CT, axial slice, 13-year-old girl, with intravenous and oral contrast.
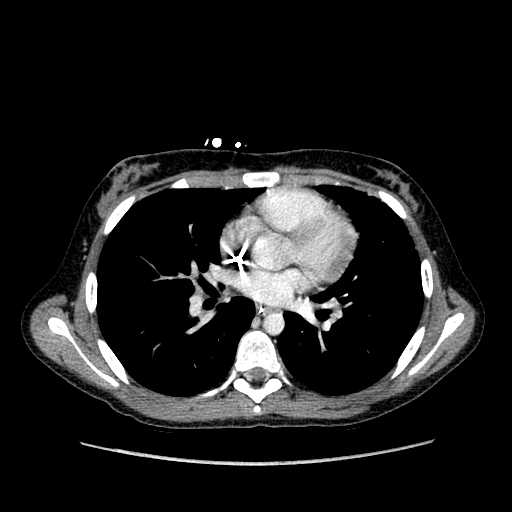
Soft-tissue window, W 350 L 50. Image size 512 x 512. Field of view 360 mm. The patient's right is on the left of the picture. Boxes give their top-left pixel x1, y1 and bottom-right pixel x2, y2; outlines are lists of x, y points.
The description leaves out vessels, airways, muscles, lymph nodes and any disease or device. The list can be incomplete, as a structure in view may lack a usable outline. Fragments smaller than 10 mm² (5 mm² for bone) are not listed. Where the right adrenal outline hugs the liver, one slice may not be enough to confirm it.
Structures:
[{"structure": "vertebral canal", "location": ["x1=248 y1=367 x2=266 y2=382"]},
{"structure": "right lung", "location": ["outline [188, 188, 258, 188, 261, 191, 242, 203, 223, 225, 218, 240, 217, 263, 210, 262, 202, 271, 192, 260, 188, 273, 179, 271, 174, 276, 163, 277, 186, 279, 193, 286, 187, 314, 194, 323, 185, 332, 189, 335, 198, 331, 215, 316, 219, 304, 238, 296, 253, 303, 254, 314, 237, 343, 228, 371, 218, 382, 197, 393, 168, 395, 138, 382, 102, 334, 97, 311, 97, 270, 106, 240, 134, 204, 163, 190]", "outline [201, 279, 209, 283, 217, 292, 215, 297, 215, 303, 213, 307, 210, 309, 207, 309, 204, 306, 204, 302, 209, 296, 200, 284]"]},
{"structure": "left lung", "location": ["outline [321, 186, 350, 188, 386, 205, 402, 222, 419, 260, 423, 300, 419, 319, 409, 340, 384, 374, 350, 393, 323, 393, 307, 386, 291, 373, 278, 348, 278, 338, 286, 326, 284, 315, 291, 312, 315, 329, 319, 353, 328, 352, 322, 334, 328, 332, 344, 315, 344, 310, 353, 304, 352, 301, 342, 301, 347, 292, 323, 301, 314, 299, 345, 273, 355, 257, 361, 235, 349, 207, 320, 191]", "x1=317 y1=310 x2=328 y2=319"]},
{"structure": "heart", "location": ["outline [287, 186, 313, 190, 340, 206, 354, 225, 355, 250, 343, 273, 318, 291, 287, 299, 256, 297, 238, 289, 228, 277, 219, 250, 221, 233, 232, 216, 252, 200, 275, 188]"]},
{"structure": "esophagus", "location": ["x1=256 y1=304 x2=268 y2=316"]},
{"structure": "right breast", "location": ["outline [167, 151, 185, 152, 189, 159, 177, 171, 119, 195, 109, 204, 98, 221, 91, 223, 86, 220, 84, 207, 88, 199, 117, 163, 133, 156]"]},
{"structure": "left breast", "location": ["outline [356, 155, 386, 160, 406, 172, 424, 192, 429, 205, 428, 216, 424, 219, 419, 218, 407, 203, 391, 188, 356, 172, 346, 162, 347, 157]"]},
{"structure": "bone", "location": ["outline [52, 317, 60, 319, 66, 325, 73, 341, 79, 348, 81, 353, 98, 370, 113, 378, 117, 382, 116, 386, 112, 385, 93, 370, 76, 349, 74, 344, 68, 338, 61, 334, 54, 333, 50, 329, 48, 325, 48, 320]", "x1=85 y1=274 x2=96 y2=311", "outline [99, 341, 102, 341, 106, 344, 121, 364, 125, 378, 127, 380, 126, 382, 121, 380, 114, 373, 104, 359, 98, 345]", "outline [130, 197, 134, 199, 131, 205, 115, 225, 108, 232, 106, 232, 104, 230, 105, 225, 111, 213, 124, 200]", "x1=173 y1=179 x2=187 y2=187", "x1=206 y1=390 x2=216 y2=395", "outline [234, 371, 234, 377, 224, 388, 221, 389, 221, 387, 229, 379]", "outline [238, 378, 243, 379, 250, 388, 255, 390, 261, 389, 269, 380, 273, 378, 277, 379, 281, 383, 281, 385, 275, 391, 263, 397, 259, 402, 256, 402, 247, 394, 241, 392, 234, 387, 234, 382]", "x1=235 y1=331 x2=281 y2=373", "x1=243 y1=172 x2=279 y2=187", "outline [381, 191, 390, 195, 399, 202, 405, 212, 405, 216, 402, 217, 399, 215, 380, 197, 379, 193]", "outline [421, 328, 423, 328, 424, 333, 422, 340, 415, 353, 406, 366, 397, 375, 393, 376, 394, 372, 398, 367, 400, 356, 415, 333]", "outline [459, 313, 463, 315, 463, 319, 458, 326, 441, 341, 426, 362, 418, 370, 410, 374, 410, 370, 434, 348, 442, 334, 446, 321, 452, 316]", "x1=421 y1=260 x2=432 y2=296"]},
{"structure": "body surface (skin)", "location": ["outline [206, 146, 249, 152, 304, 148, 345, 150, 381, 158, 401, 168, 432, 203, 459, 263, 481, 301, 483, 330, 475, 348, 416, 399, 375, 419, 337, 427, 196, 430, 154, 427, 118, 413, 52, 371, 26, 344, 22, 335, 22, 314, 30, 299, 59, 266, 91, 193, 104, 176, 126, 158]"]}]